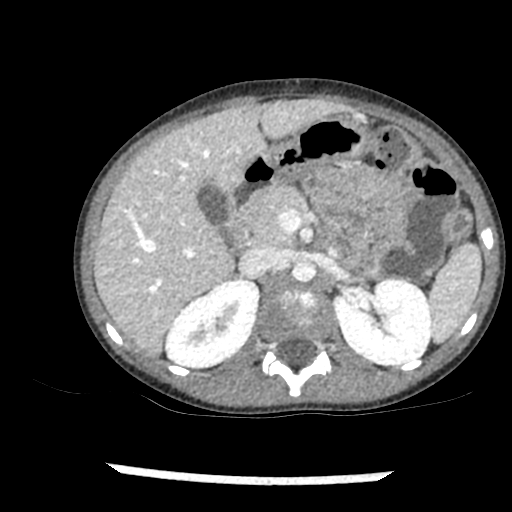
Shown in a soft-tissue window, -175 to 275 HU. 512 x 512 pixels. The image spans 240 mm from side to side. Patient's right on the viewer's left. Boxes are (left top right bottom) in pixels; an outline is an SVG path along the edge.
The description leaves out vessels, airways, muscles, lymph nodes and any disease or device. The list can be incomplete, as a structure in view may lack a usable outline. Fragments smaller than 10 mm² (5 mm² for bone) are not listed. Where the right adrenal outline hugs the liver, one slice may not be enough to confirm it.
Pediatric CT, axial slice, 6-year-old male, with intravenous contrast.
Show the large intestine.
At (370 124 423 171); (445 206 474 246).
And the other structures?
- Spinal canal: (275 335 317 366)
- Liver: outline M290 98L332 100L353 108L318 117L292 133L272 140L249 160L243 168L241 181L232 189L210 176L194 187L191 198L195 209L235 258L236 268L224 280L200 292L181 307L167 327L159 357L146 354L110 316L93 278L96 240L115 183L142 149L173 128L235 106Z
- Gallbladder: outline M207 178L226 189L232 200L235 211L233 222L235 247L233 251L229 250L222 243L217 233L202 217L194 202L193 195L196 187Z
- Spleen: outline M468 242L475 243L481 253V272L477 292L449 338L445 342L437 344L431 338L432 315L428 301L429 295L439 270L455 249Z
- Stomach: outline M334 116L348 117L362 123L371 135L368 148L351 159L329 161L292 181H280L276 176V169L267 157V148L320 118Z
- Pancreas: outline M281 184L297 188L304 195L308 206L304 211L292 206L284 207L276 217L278 227L295 238V247L256 245L238 248L235 220L242 207L250 201L254 192Z
- Duodenum: outline M262 151L265 152V156L268 162L274 168L275 177L279 183L253 191L248 200L241 206L238 213L236 214V206L231 192L244 179V169L246 166Z
- Small intestine: outline M424 158L444 165L455 177L459 189V203L443 225L446 245L442 261L427 281L417 283L397 277L361 279L339 264L334 247L315 249L316 218L310 197L300 184L303 177L333 162L360 160L380 172L394 173Z
- Right kidney: outline M233 280L251 281L259 289L254 324L244 344L226 359L208 367L191 368L171 361L165 353V341L177 315L193 299Z
- Left kidney: outline M387 279L401 280L416 286L425 296L431 320L425 351L413 360L396 365L375 363L356 353L341 333L333 305L335 297L340 295L350 305L378 318L374 307V291L378 283Z
- Skeleton: (106 323 122 344); (168 365 188 376); outline M269 351L272 352L275 358L288 367L295 375H297L305 367L309 366L322 351L326 353L331 367L330 370L327 371L324 375H311L300 386L299 395L293 396L289 393L290 387L279 374L275 373L270 375L262 369L263 360Z; (401 359 420 370); (461 313 476 334); (481 228 493 249)
- Outer skin contour: outline M274 78H322L349 82L414 108L443 129L465 152L483 178L497 209L506 243L507 266L499 300L487 328L469 354L448 374L397 403L365 411L273 413L255 417L197 408L159 393L121 367L98 341L82 311L73 269L76 229L86 196L110 158L143 127L183 102L229 84Z